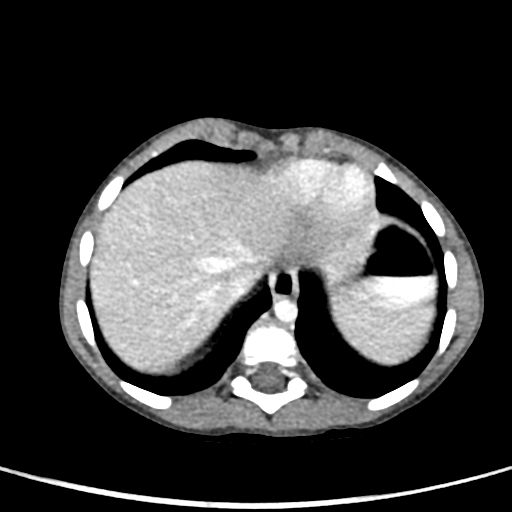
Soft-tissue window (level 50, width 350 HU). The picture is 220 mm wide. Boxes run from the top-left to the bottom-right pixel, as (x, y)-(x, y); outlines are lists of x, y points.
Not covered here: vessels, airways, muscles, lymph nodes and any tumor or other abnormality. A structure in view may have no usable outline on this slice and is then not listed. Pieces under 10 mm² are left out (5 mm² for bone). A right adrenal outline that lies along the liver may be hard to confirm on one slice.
Pediatric CT, axial slice, 3 y, girl, with contrast.
Structures:
| Organ or tissue | Where |
|---|---|
| Spinal canal | (250, 361)-(284, 393) |
| Right lung | outline (266, 296) (269, 299) (268, 305) (245, 328) (239, 348) (234, 357) (225, 365) (219, 376) (207, 385) (198, 388) (190, 388) (182, 393) (158, 393) (127, 380) (116, 371) (111, 363) (111, 361) (113, 361) (126, 374) (135, 379) (142, 380) (154, 386) (171, 388) (175, 384) (182, 383) (181, 386) (183, 388) (189, 388) (190, 386) (186, 382) (211, 362) (215, 361) (216, 355) (224, 350) (230, 335) (238, 324) (240, 316) (250, 308) (253, 308); outline (193, 140) (196, 142) (204, 142) (216, 148) (228, 150) (231, 152) (246, 153) (248, 156) (242, 159) (230, 159) (222, 157) (182, 157) (174, 161) (164, 163) (158, 167) (154, 167) (152, 169) (144, 169) (148, 163) (169, 152) (179, 144) (184, 142) (191, 142) |
| Left lung | outline (303, 283) (306, 284) (317, 305) (323, 333) (334, 350) (343, 358) (362, 370) (388, 376) (411, 364) (435, 341) (427, 362) (416, 375) (378, 395) (352, 395) (332, 387) (304, 356) (296, 337); outline (378, 179) (384, 180) (401, 191) (421, 211) (421, 214) (430, 228) (437, 245) (440, 262) (428, 236) (414, 222) (401, 211) (396, 212) (380, 206) (378, 201) |
| Heart | outline (283, 154) (335, 156) (365, 166) (374, 178) (374, 215) (333, 249) (322, 247) (309, 236) (266, 175) (270, 163) |
| Esophagus | (269, 266)-(298, 302) |
| Liver | outline (191, 160) (239, 163) (259, 170) (305, 236) (326, 252) (336, 250) (352, 233) (372, 219) (373, 222) (354, 260) (327, 282) (322, 273) (311, 265) (273, 263) (196, 351) (172, 367) (144, 373) (120, 359) (100, 329) (90, 293) (92, 255) (100, 224) (127, 185) (157, 169) |
| Spleen | outline (334, 298) (385, 313) (406, 314) (430, 304) (434, 306) (434, 311) (418, 348) (401, 361) (383, 363) (364, 355) (345, 338) (332, 317) |
| Stomach | outline (387, 215) (397, 218) (419, 234) (435, 264) (437, 281) (433, 300) (408, 311) (368, 307) (330, 291) (332, 280) (355, 262) (375, 223) |
| Bones | (77, 303)-(93, 340); (80, 234)-(93, 262); (99, 178)-(121, 207); outline (125, 384) (130, 384) (143, 390) (163, 396) (169, 401) (169, 403) (165, 407) (153, 407) (148, 405) (128, 393) (124, 388); outline (237, 378) (245, 379) (253, 389) (265, 394) (278, 394) (283, 392) (288, 387) (290, 382) (294, 379) (301, 380) (304, 384) (304, 389) (298, 397) (283, 404) (274, 411) (268, 412) (253, 401) (242, 397) (235, 392) (233, 383); (244, 327)-(293, 365); (370, 382)-(414, 409); (377, 165)-(393, 180); (423, 204)-(443, 233); (440, 312)-(455, 347); (444, 254)-(457, 284) |
| Skin surface | outline (200, 118) (225, 118) (271, 128) (315, 126) (356, 136) (400, 162) (449, 211) (477, 261) (483, 286) (483, 313) (477, 332) (463, 356) (428, 395) (402, 413) (361, 429) (307, 437) (196, 435) (171, 429) (137, 413) (113, 397) (84, 368) (66, 340) (58, 309) (62, 266) (74, 227) (96, 189) (127, 156) (157, 134) |